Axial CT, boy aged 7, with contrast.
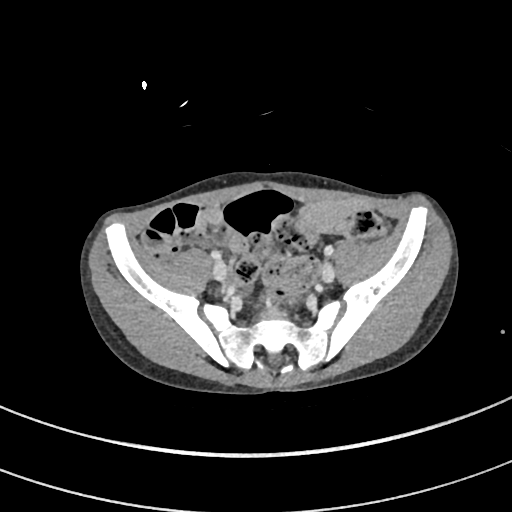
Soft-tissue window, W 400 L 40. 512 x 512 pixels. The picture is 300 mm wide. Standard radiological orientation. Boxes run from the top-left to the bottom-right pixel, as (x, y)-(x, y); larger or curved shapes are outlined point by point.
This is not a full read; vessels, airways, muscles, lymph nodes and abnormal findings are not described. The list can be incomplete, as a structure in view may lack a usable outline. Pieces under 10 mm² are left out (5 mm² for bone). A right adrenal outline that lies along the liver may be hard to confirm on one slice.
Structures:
[{"structure": "small intestine", "location": ["outline (182, 201) (216, 207) (224, 223) (240, 239) (237, 251) (233, 253) (224, 245) (186, 244) (169, 259) (160, 260) (153, 257) (142, 242) (143, 230) (158, 211)", "outline (347, 198) (359, 198) (370, 203) (372, 206) (359, 207) (354, 209) (347, 217) (335, 222) (326, 233) (323, 233) (315, 228) (299, 211) (301, 206) (310, 202) (340, 200)"]},
{"structure": "large intestine", "location": ["outline (261, 188) (273, 188) (291, 196) (296, 211) (318, 234) (309, 251) (319, 260) (320, 271) (308, 289) (289, 300) (273, 297) (261, 300) (259, 295) (263, 285) (260, 274) (246, 297) (239, 295) (234, 285) (233, 268) (242, 239) (224, 221) (222, 207) (235, 197)", "outline (360, 209) (369, 210) (381, 218) (387, 220) (390, 223) (389, 232) (382, 236) (362, 239) (350, 239) (341, 234) (330, 233) (330, 229) (335, 224) (346, 220) (355, 211)"]},
{"structure": "bones", "location": ["outline (114, 223) (123, 225) (134, 257) (151, 279) (172, 292) (193, 296) (199, 302) (196, 308) (197, 315) (215, 338) (221, 353) (227, 360) (226, 366) (216, 361) (171, 316) (144, 297) (123, 276) (114, 261) (106, 233) (106, 229)", "outline (332, 302) (338, 302) (339, 307) (333, 323) (325, 330) (327, 336) (325, 354) (305, 369) (298, 364) (299, 350) (290, 342) (277, 351) (270, 351) (261, 343) (256, 343) (252, 347) (252, 354) (262, 366) (258, 367) (254, 361) (248, 368) (238, 365) (227, 356) (220, 342) (220, 332) (204, 312) (204, 306) (207, 304) (224, 308) (230, 324) (242, 329) (251, 328) (265, 320) (283, 320) (301, 328) (311, 328) (317, 322) (320, 311)", "(280, 366)-(291, 376)", "outline (418, 207) (426, 209) (425, 226) (412, 264) (403, 277) (375, 305) (339, 351) (326, 360) (332, 332) (347, 309) (345, 293) (353, 285) (376, 274) (390, 260) (402, 239) (412, 209)"]},
{"structure": "skin surface", "location": ["outline (237, 171) (303, 172) (374, 192) (420, 192) (432, 198) (449, 219) (458, 253) (455, 293) (447, 316) (434, 337) (416, 355) (389, 371) (292, 393) (232, 395) (190, 391) (149, 379) (124, 363) (98, 333) (84, 299) (80, 258) (90, 231) (109, 211) (158, 200) (206, 178)"]}]